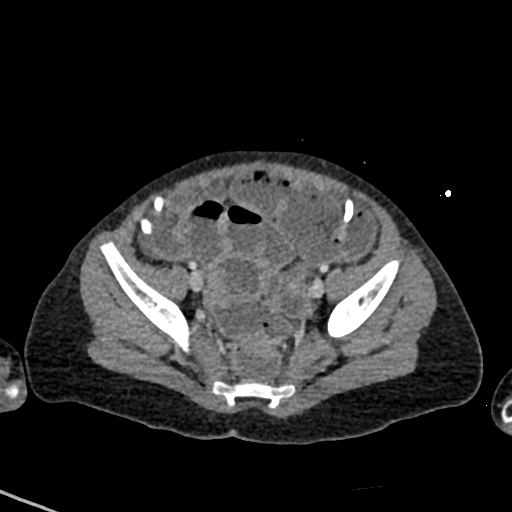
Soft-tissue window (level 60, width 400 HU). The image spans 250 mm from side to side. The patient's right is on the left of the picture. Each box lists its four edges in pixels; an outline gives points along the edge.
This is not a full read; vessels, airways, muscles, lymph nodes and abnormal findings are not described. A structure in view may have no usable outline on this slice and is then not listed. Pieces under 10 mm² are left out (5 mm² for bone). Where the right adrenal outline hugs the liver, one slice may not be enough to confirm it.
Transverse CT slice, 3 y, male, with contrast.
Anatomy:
| Organ or tissue | Where |
|---|---|
| Large intestine | outline (250, 169) (267, 170) (289, 180) (313, 182) (347, 208) (368, 210) (376, 221) (375, 238) (365, 255) (355, 260) (322, 263) (307, 273) (307, 309) (302, 316) (289, 320) (291, 331) (280, 343) (226, 337) (215, 321) (209, 284) (201, 265) (193, 259) (160, 258) (154, 252) (148, 235) (149, 215) (164, 203) (168, 193) (195, 188) (209, 178) (227, 179); about 56.9 cm² on this slice |
| Rectum | left=231, top=340, right=281, bottom=378; about 3.9 cm² on this slice |
| Skeleton | outline (109, 243) (115, 247) (125, 262) (143, 282) (177, 306) (185, 319) (188, 329) (187, 346) (185, 348) (158, 327) (125, 292) (102, 251) (102, 247); outline (215, 381) (222, 382) (230, 386) (242, 384) (260, 384) (268, 386) (270, 388) (276, 388) (286, 384) (291, 384) (294, 388) (294, 391) (289, 396) (283, 398) (281, 396) (277, 404) (274, 406) (271, 405) (271, 401) (269, 398) (259, 395) (238, 395) (234, 398) (232, 403) (229, 403) (224, 394) (218, 394) (213, 392) (212, 386); outline (392, 261) (397, 263) (397, 270) (387, 291) (374, 310) (349, 333) (341, 336) (332, 335) (328, 330) (328, 321) (336, 306) (371, 279) (386, 264) |
| Outer skin contour | outline (224, 150) (291, 150) (319, 156) (358, 174) (393, 200) (445, 269) (469, 315) (483, 358) (485, 385) (480, 392) (454, 407) (405, 419) (367, 435) (299, 445) (229, 438) (195, 439) (84, 405) (40, 399) (31, 399) (14, 409) (1, 411) (1, 340) (12, 343) (24, 336) (42, 293) (82, 237) (147, 182) (185, 162); left=490, top=373, right=510, bottom=433 |